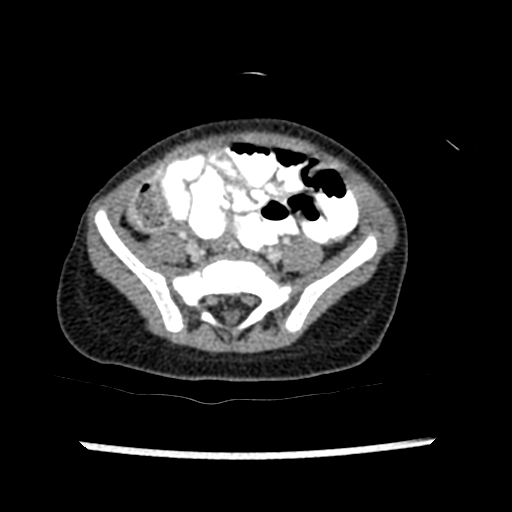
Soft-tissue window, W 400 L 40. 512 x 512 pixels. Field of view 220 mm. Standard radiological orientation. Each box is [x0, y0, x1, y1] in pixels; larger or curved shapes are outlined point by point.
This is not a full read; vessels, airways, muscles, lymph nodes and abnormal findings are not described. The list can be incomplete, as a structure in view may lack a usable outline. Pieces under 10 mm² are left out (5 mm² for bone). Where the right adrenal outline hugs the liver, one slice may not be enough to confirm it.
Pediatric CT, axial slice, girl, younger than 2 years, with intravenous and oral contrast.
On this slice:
Large intestine: outline 146,180 155,180 164,188 167,196 169,217 173,222 186,223 206,240 214,240 231,225 237,228 236,236 220,249 206,251 178,232 141,232 133,228 127,220 127,204 132,193. The small intestine is at outline 225,142 276,146 328,160 341,170 355,196 358,223 336,241 312,242 290,236 251,251 240,245 239,230 233,224 219,235 205,238 190,225 174,221 169,213 166,191 154,178 154,172 162,164 184,160. Skeleton: outline 100,210 105,213 115,234 127,249 147,269 158,273 165,279 166,289 171,303 176,307 181,318 181,327 177,331 169,330 166,327 162,314 148,288 109,246 100,233 95,221 95,216; outline 219,260 253,263 280,288 290,288 287,299 245,327 240,326 262,303 262,299 255,293 245,291 209,293 202,295 195,304 186,302 174,287 174,280 190,277 195,272 201,274 205,267; [202, 312, 213, 322]; outline 369,236 372,236 375,239 375,252 369,258 328,286 315,300 306,314 301,326 295,331 289,330 286,327 286,322 298,304 304,290 317,280 323,278 338,268. Outer skin contour at outline 228,118 277,118 316,130 360,158 397,199 407,228 405,275 395,311 381,342 360,363 335,373 293,381 184,381 96,361 83,355 66,338 58,319 56,294 62,266 88,203 123,166 156,142 186,128.